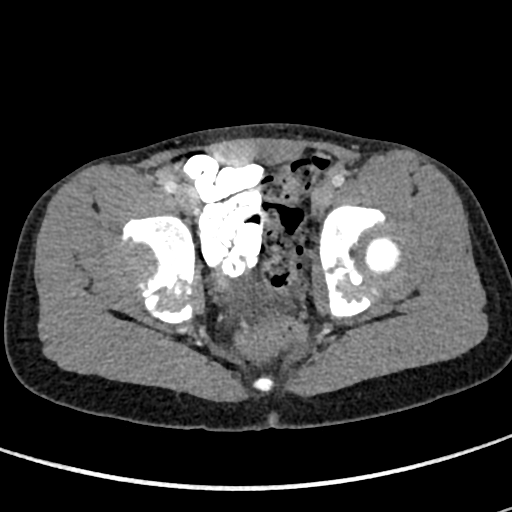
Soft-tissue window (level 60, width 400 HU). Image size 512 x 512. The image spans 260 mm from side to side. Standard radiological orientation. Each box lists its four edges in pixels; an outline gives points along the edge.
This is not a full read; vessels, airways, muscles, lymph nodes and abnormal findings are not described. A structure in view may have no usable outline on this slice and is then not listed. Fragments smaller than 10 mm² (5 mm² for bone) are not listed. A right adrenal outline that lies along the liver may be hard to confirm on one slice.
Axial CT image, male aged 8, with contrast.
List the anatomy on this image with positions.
- Small intestine: outline (196, 154) (206, 154) (222, 166) (255, 163) (264, 169) (259, 190) (265, 221) (256, 263) (227, 288) (216, 283) (200, 248) (198, 217) (204, 202) (182, 169) (187, 159)
- Large intestine: outline (308, 154) (330, 159) (331, 162) (301, 204) (306, 218) (304, 237) (308, 250) (305, 278) (301, 290) (286, 296) (273, 296) (262, 289) (256, 275) (267, 219) (261, 206) (260, 184) (268, 169)
- Rectum: left=235, top=314, right=305, bottom=365
- Right femoral head: left=127, top=258, right=139, bottom=269
- Left femoral head: left=366, top=238, right=399, bottom=272
- Other bones: outline (157, 216) (171, 216) (178, 219) (187, 228) (193, 245) (192, 280) (190, 282) (181, 280) (178, 294) (171, 285) (160, 285) (153, 291) (157, 297) (155, 308) (158, 311) (176, 312) (186, 306) (191, 308) (191, 315) (187, 319) (175, 323) (157, 317) (146, 306) (143, 291) (158, 273) (158, 260) (153, 250) (146, 243) (123, 236) (124, 227) (131, 220); left=257, top=379, right=270, bottom=389; outline (341, 206) (372, 208) (383, 215) (381, 221) (363, 230) (348, 250) (353, 266) (361, 277) (360, 282) (353, 284) (345, 275) (335, 287) (348, 301) (359, 301) (363, 298) (369, 301) (366, 308) (352, 315) (335, 315) (332, 312) (329, 290) (320, 258) (320, 239) (324, 222) (331, 212)
- Skin surface: outline (265, 123) (304, 124) (403, 144) (454, 171) (477, 198) (501, 251) (510, 262) (510, 366) (471, 389) (387, 417) (320, 429) (274, 429) (237, 434) (158, 429) (99, 417) (48, 401) (25, 387) (14, 374) (1, 347) (1, 308) (18, 238) (37, 200) (61, 178) (97, 158) (195, 131)